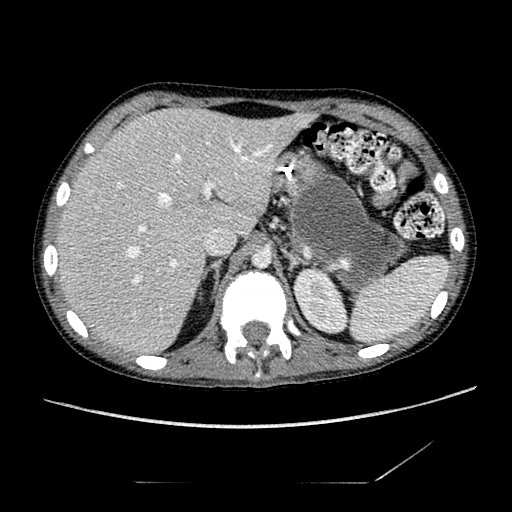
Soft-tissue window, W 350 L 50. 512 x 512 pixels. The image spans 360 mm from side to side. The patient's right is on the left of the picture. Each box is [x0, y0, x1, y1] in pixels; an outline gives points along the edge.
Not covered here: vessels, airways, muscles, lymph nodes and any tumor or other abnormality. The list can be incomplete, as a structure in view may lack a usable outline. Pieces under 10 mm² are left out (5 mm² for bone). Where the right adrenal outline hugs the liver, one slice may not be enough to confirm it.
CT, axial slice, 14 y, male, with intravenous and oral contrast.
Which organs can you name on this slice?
Liver, right adrenal gland, spinal canal, stomach, left adrenal gland, pancreas, left kidney, large intestine, spleen and small intestine.
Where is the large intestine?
Outline 315,120 342,120 389,136 402,151 401,158 393,167 397,178 395,187 376,191 367,179 352,174 342,161 337,162 307,151 300,142 300,134 306,125; [392, 175, 446, 240].
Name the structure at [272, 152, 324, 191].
Stomach.
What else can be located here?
- Liver: outline 170,108 205,109 248,120 282,118 301,112 319,114 275,158 269,198 254,227 241,236 227,254 204,257 197,288 171,343 156,352 135,353 101,339 68,304 59,274 58,234 72,186 91,156 132,120 149,112
- Right adrenal gland: outline 222,257 224,257 225,260 220,268 219,281 214,298 212,302 210,302 210,296 214,282 214,271 211,270 202,284 203,302 201,303 199,301 199,285 202,274 208,265
- Spinal canal: [243, 321, 268, 342]
- Left adrenal gland: outline 280,246 284,246 291,254 297,255 307,261 307,265 295,265 292,269 291,276 289,276 288,268 290,260 282,254
- Pancreas: outline 324,175 338,178 349,186 361,203 366,220 393,234 404,247 393,265 356,289 348,289 333,269 319,264 304,249 292,228 290,207 295,194
- Left kidney: outline 312,267 321,269 328,276 343,302 348,321 345,329 340,333 329,334 315,328 305,317 296,299 294,293 296,277 302,270
- Spleen: outline 428,255 442,255 448,267 439,291 423,316 407,330 384,339 365,342 353,338 349,332 350,318 360,291 405,262
- Small intestine: outline 405,159 411,161 416,166 418,173 407,179 404,191 391,206 382,210 375,208 371,203 372,194 377,192 388,192 395,189 398,186 399,178 396,171
- Skeleton: [44, 246, 57, 274]; [56, 182, 69, 205]; outline 69,310 72,311 85,326 87,336 85,337 78,333 71,326 67,318 67,312; [85, 144, 93, 152]; [136, 355, 166, 370]; outline 249,272 271,276 283,291 285,312 282,330 290,344 288,358 283,355 278,344 269,344 266,341 271,328 267,322 258,319 251,319 240,326 246,344 243,347 234,348 234,362 230,362 226,356 225,346 228,336 221,323 223,298 230,284 239,276; [288, 321, 299, 334]; [358, 343, 388, 358]; [431, 292, 447, 317]; [434, 174, 447, 193]; [450, 228, 463, 250]
- Outer skin contour: outline 153,82 188,82 236,88 351,88 385,98 415,119 455,171 467,197 475,228 476,251 471,280 446,329 419,353 367,375 263,390 151,385 117,375 76,353 53,325 36,288 32,246 38,212 52,177 87,126 123,93